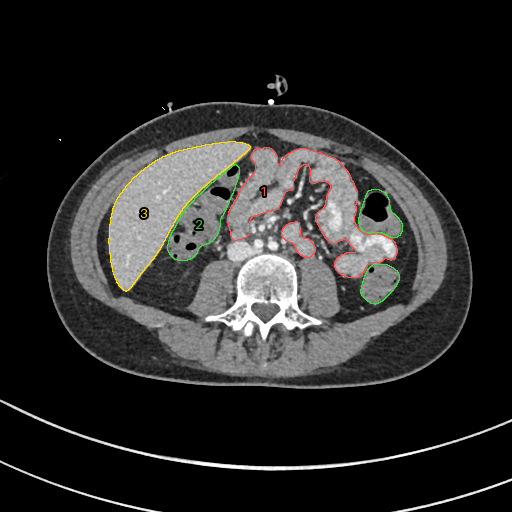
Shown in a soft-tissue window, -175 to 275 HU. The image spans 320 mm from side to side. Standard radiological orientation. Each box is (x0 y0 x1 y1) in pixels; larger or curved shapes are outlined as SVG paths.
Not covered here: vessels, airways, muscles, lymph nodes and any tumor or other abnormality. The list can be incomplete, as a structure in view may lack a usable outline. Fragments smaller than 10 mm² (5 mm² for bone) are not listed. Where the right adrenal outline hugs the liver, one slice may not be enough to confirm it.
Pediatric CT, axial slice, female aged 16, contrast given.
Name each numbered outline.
1: small intestine
2: large intestine
3: liver
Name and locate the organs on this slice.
[{"structure": "liver", "location": ["outline M228 141L242 142L250 148L186 204L154 258L132 286L123 290L112 271L108 243L112 208L119 194L134 176L162 156Z"]},
{"structure": "small intestine", "location": ["outline M263 147L275 152L279 164L286 154L299 148L338 160L348 171L357 191L354 216L357 227L364 233L382 234L392 239L397 248L395 258L368 264L358 277L344 276L335 269L334 262L338 256L355 250L345 239L329 242L321 232L315 216L325 204L330 185L325 181L311 183L310 169L305 164L298 169L293 187L285 192L279 207L253 216L249 222V234L233 240L227 222L228 211L240 188L255 170V163L250 157L253 150Z", "outline M295 221L299 222L301 236L308 238L315 247V251L310 257H304L300 255L296 251L294 245L291 242L285 240L281 235L282 228L286 224Z"]},
{"structure": "large intestine", "location": ["outline M234 164L239 167V174L233 193L220 219L217 235L209 243L202 245L192 258L187 260L174 259L167 250V244L178 218L198 194Z", "outline M371 189H379L387 195L391 211L399 218L402 223V231L397 237H390L381 232H365L360 228L358 223L360 209L367 191Z", "outline M372 264H387L397 270L399 274V280L393 290L382 301L375 304L367 301L360 293L364 275L367 269Z"]},
{"structure": "bones", "location": ["outline M264 254L283 258L293 266L297 306L304 314L320 323H312L301 328L296 325L291 329L281 322L274 323L263 338L259 325L254 321L251 322L250 334L246 335L244 324L235 330L219 319H206L211 315L222 314L233 306L238 295L237 282L242 267L256 256Z with a hole M254 302H274L280 310L265 324L250 309Z"]},
{"structure": "skin surface", "location": ["outline M204 102L302 104L334 112L388 142L429 179L453 209L463 229L471 259V299L467 315L453 342L436 359L399 379L354 387L295 389L260 384L196 385L143 377L117 369L89 353L70 334L54 306L46 272L48 239L60 203L80 175L123 136L170 110Z"]}]